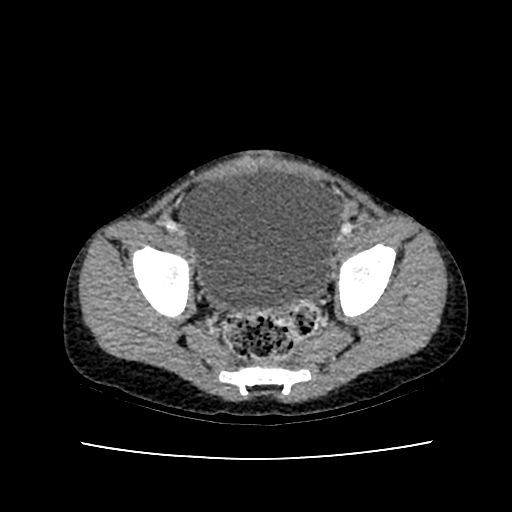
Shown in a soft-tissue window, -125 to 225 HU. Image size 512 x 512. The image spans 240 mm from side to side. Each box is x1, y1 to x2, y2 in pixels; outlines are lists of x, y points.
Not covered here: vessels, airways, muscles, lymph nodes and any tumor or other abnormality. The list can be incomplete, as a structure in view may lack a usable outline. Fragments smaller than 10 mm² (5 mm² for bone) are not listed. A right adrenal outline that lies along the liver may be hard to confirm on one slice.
Transverse CT slice, 3 y, male, with intravenous contrast.
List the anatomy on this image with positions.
| Structure | Location |
|---|---|
| Urinary bladder | outline [260, 169, 312, 178, 328, 187, 338, 198, 341, 216, 333, 241, 327, 285, 320, 295, 289, 305, 264, 309, 224, 308, 213, 303, 202, 288, 178, 214, 184, 199, 197, 185, 213, 178] |
| Rectum | outline [232, 312, 275, 312, 297, 341, 297, 348, 293, 355, 284, 360, 267, 362, 245, 361, 234, 356, 227, 349, 220, 333, 225, 316] |
| Large intestine | x1=277 y1=300 x2=323 y2=340 |
| Bones | outline [146, 246, 179, 256, 187, 263, 188, 296, 183, 310, 176, 316, 160, 313, 147, 300, 138, 285, 134, 274, 133, 255]; outline [251, 367, 280, 368, 294, 372, 307, 370, 310, 374, 310, 378, 304, 381, 293, 383, 290, 386, 290, 391, 287, 394, 282, 393, 284, 388, 282, 383, 255, 383, 253, 385, 246, 385, 245, 389, 247, 393, 243, 395, 236, 384, 222, 381, 219, 377, 222, 371, 238, 372, 242, 369]; outline [378, 244, 390, 247, 395, 252, 386, 286, 371, 307, 358, 315, 348, 316, 344, 313, 339, 298, 340, 269, 348, 259] |
| Skin surface | outline [252, 149, 290, 152, 317, 161, 405, 212, 443, 242, 459, 268, 468, 304, 465, 335, 449, 360, 431, 373, 379, 397, 331, 411, 289, 417, 235, 417, 182, 411, 101, 385, 76, 370, 64, 345, 63, 303, 68, 274, 86, 241, 99, 228, 190, 170, 226, 154] |